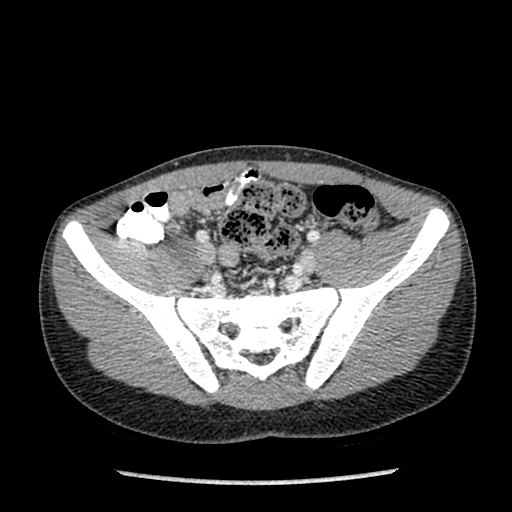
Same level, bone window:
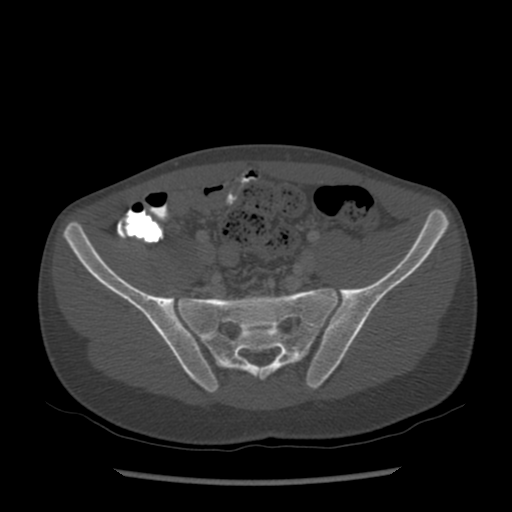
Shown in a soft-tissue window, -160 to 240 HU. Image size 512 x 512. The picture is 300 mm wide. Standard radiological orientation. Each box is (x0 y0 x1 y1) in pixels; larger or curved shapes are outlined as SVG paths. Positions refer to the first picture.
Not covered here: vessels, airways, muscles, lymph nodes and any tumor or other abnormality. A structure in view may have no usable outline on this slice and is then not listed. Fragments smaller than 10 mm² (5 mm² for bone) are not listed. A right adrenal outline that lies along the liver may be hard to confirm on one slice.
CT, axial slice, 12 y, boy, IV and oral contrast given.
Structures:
- Small bowel: outline M252 164L258 165L262 172L249 179L226 206L208 215H199L190 211L187 219L179 220L170 216L168 221L164 222L149 209L143 197L155 190L165 191L214 183Z; (218 246 238 266)
- Large bowel: (116 199 164 243); outline M263 179L293 184L302 190L306 199L304 212L285 220L302 237L297 251L286 259L252 255L218 235L221 217L241 191L249 183Z; outline M342 183L361 184L372 193L379 213V224L374 230L369 232L356 231L336 221L325 219L316 211L310 197L314 186Z
- Bone: outline M433 209L442 211L447 217L446 230L422 263L374 306L340 362L315 388L306 383V375L320 345L326 322L301 359L279 367L262 379L241 369L219 366L209 349L198 340L201 354L217 381V388L208 391L186 373L148 319L84 267L63 235L69 223L77 222L102 259L122 279L157 296L172 297L176 301L181 298H210L216 293L225 299L277 297L293 291L319 288L339 291L373 283L403 258Z with a hole M297 316L302 321L299 328L291 334L282 333L279 323Z with a hole M221 321H230L240 327L235 339L231 340L217 330Z with a hole M271 347H277L279 352L264 366L252 364L239 354L243 348L258 351Z
- Body surface (skin): outline M249 144L291 145L331 152L431 188L455 207L463 223L473 261L476 320L465 371L454 389L439 403L391 425L347 437L191 444L150 437L114 425L85 407L61 382L46 352L38 308L42 257L59 215L79 199L173 158L210 148Z